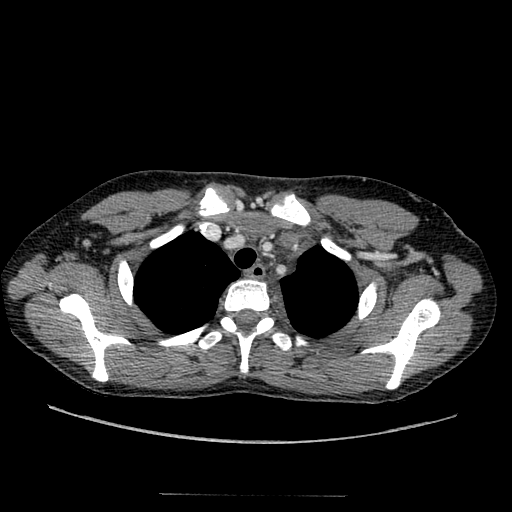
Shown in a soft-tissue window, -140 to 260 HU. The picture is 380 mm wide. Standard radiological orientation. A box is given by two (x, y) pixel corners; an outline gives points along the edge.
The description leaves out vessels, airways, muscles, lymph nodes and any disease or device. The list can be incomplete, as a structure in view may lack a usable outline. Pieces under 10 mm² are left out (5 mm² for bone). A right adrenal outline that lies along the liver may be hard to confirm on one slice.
Axial CT, boy, 15 years old, IV and oral contrast given.
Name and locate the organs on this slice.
Vertebral canal: (236, 308)-(257, 327)
Right lung: outline (189, 232) (197, 232) (213, 243) (239, 274) (222, 289) (211, 317) (192, 329) (169, 333) (161, 329) (136, 302) (134, 283) (143, 264) (159, 248)
Left lung: outline (315, 246) (340, 260) (349, 269) (357, 290) (357, 302) (349, 318) (340, 327) (320, 337) (307, 335) (294, 327) (286, 310) (280, 284) (283, 278) (296, 270) (300, 257)
Esophagus: (243, 265)-(264, 279)
Bone: outline (72, 294) (77, 294) (85, 300) (93, 317) (93, 323) (99, 332) (106, 335) (120, 336) (129, 343) (113, 343) (105, 347) (103, 351) (103, 360) (108, 377) (104, 381) (101, 381) (92, 375) (95, 367) (95, 356) (82, 329) (80, 320) (73, 314) (63, 312) (59, 306) (59, 303) (63, 298); (118, 261)-(133, 304); outline (179, 225) (182, 227) (182, 231) (178, 235) (156, 247) (152, 247) (150, 245) (150, 243) (153, 240); outline (199, 328) (202, 328) (199, 335) (192, 342) (186, 345) (166, 346) (160, 343) (163, 340) (167, 340); outline (216, 330) (221, 332) (221, 337) (215, 345) (212, 345) (206, 349) (200, 347) (198, 344) (199, 342) (212, 331); (199, 188)-(229, 216); outline (224, 317) (228, 317) (232, 320) (236, 326) (235, 331) (240, 333) (244, 338) (255, 332) (256, 326) (265, 317) (269, 317) (273, 320) (273, 324) (270, 328) (271, 332) (269, 334) (266, 335) (262, 332) (256, 334) (252, 339) (247, 358) (247, 370) (245, 372) (242, 371) (240, 368) (242, 361) (240, 340) (236, 333) (228, 331) (224, 328) (221, 323) (221, 320); (224, 280)-(269, 311); outline (292, 194) (308, 213) (310, 219) (304, 225) (288, 221) (272, 214) (272, 208) (276, 204) (282, 206) (284, 204) (285, 198); (272, 332)-(291, 350); (297, 338)-(305, 345); outline (324, 238) (327, 238) (339, 248) (347, 252) (350, 256) (349, 259) (341, 258) (328, 251) (321, 243) (322, 239); (359, 283)-(376, 319); outline (424, 299) (428, 299) (436, 304) (439, 310) (439, 319) (431, 327) (422, 330) (418, 334) (413, 354) (402, 371) (398, 385) (393, 388) (388, 388) (386, 385) (393, 373) (395, 356) (390, 352) (362, 352) (368, 348) (388, 343) (394, 339) (399, 333) (403, 322) (416, 304)
Body surface (skin): outline (146, 170) (231, 172) (287, 178) (350, 175) (381, 180) (408, 190) (445, 211) (480, 249) (495, 287) (495, 313) (491, 326) (479, 346) (465, 360) (428, 387) (405, 399) (376, 405) (309, 403) (255, 393) (224, 393) (193, 399) (147, 399) (112, 397) (89, 391) (57, 372) (16, 337) (2, 297) (1, 271) (21, 242) (57, 212) (113, 178)